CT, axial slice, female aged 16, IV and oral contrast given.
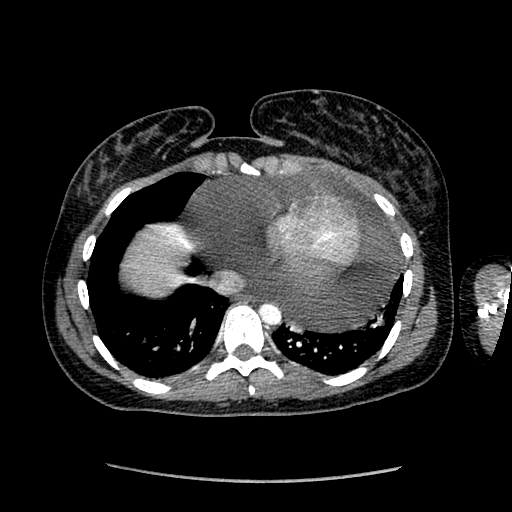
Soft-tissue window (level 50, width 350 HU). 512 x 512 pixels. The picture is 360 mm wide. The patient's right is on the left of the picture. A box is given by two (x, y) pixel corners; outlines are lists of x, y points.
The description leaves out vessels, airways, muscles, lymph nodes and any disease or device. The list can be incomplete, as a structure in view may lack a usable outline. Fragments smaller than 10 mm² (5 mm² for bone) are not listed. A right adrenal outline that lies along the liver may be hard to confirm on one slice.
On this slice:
- Right breast: outline (181, 107) (202, 107) (212, 115) (214, 127) (203, 140) (163, 167) (121, 183) (88, 219) (73, 223) (62, 217) (62, 205) (74, 174) (106, 138) (135, 120)
- Right lung: outline (180, 172) (201, 174) (203, 179) (178, 214) (169, 219) (143, 223) (132, 233) (116, 266) (117, 292) (135, 312) (148, 303) (169, 300) (189, 285) (208, 288) (227, 304) (213, 341) (200, 359) (146, 373) (134, 363) (121, 361) (102, 339) (90, 304) (88, 277) (96, 241) (114, 211) (132, 194) with a hole (194, 316) (198, 318) (194, 331) (195, 348) (188, 354) (187, 327) with a hole (180, 339) (184, 340) (183, 347) (174, 355) (171, 348) with a hole (153, 345) (161, 347) (154, 353) (150, 351)
- Liver: outline (154, 222) (169, 222) (178, 226) (190, 243) (190, 260) (186, 275) (179, 287) (163, 298) (137, 295) (125, 288) (118, 276) (122, 258) (133, 236) (141, 228)
- Esophagus: (230, 293)-(252, 302)
- Vertebral canal: (234, 345)-(253, 360)
- Left breast: outline (302, 89) (338, 91) (364, 98) (391, 111) (413, 128) (432, 152) (443, 175) (446, 203) (442, 211) (429, 217) (416, 215) (387, 187) (363, 173) (326, 159) (291, 151) (261, 138) (250, 121) (256, 101) (269, 94)
- Heart: outline (312, 192) (330, 192) (341, 196) (354, 210) (360, 225) (360, 246) (356, 256) (344, 270) (324, 279) (305, 279) (287, 271) (274, 256) (266, 233) (268, 218) (277, 206)
- Left lung: outline (399, 280) (401, 298) (393, 324) (383, 344) (373, 355) (350, 370) (335, 375) (316, 371) (286, 357) (272, 339) (273, 332) (281, 325) (297, 333) (342, 332) (361, 328) (368, 323) (375, 327) (382, 321) (383, 309) (390, 292)
- Bone: (77, 281)-(88, 308); (82, 236)-(95, 259); outline (94, 336) (97, 336) (99, 338) (118, 368) (112, 366) (99, 352) (93, 342); outline (128, 187) (130, 189) (128, 194) (109, 214) (107, 214) (105, 212) (105, 209) (110, 200) (117, 193) (124, 188); (134, 379)-(169, 394); outline (230, 354) (242, 361) (248, 360) (251, 357) (261, 356) (266, 361) (274, 362) (283, 375) (279, 378) (266, 368) (255, 367) (245, 376) (242, 375) (236, 368) (231, 367) (220, 372) (212, 379) (208, 379) (206, 376) (212, 365) (215, 363) (222, 362); (223, 305)-(264, 352); (241, 163)-(259, 175); (248, 386)-(254, 394); outline (359, 367) (365, 369) (364, 373) (354, 381) (347, 384) (333, 386) (324, 381) (346, 374); outline (376, 194) (382, 196) (391, 204) (394, 209) (393, 215) (386, 213) (379, 206) (374, 197); outline (397, 321) (400, 323) (400, 330) (398, 336) (387, 353) (380, 357) (379, 355) (384, 343); (400, 233)-(413, 256); (403, 270)-(413, 295)
- Body surface (skin): outline (301, 89) (334, 90) (370, 100) (397, 115) (424, 140) (439, 164) (447, 188) (449, 247) (451, 263) (457, 273) (485, 256) (499, 254) (511, 257) (510, 301) (489, 356) (484, 360) (477, 359) (457, 337) (440, 367) (421, 385) (376, 401) (303, 415) (196, 417) (172, 412) (124, 411) (108, 407) (84, 393) (56, 361) (42, 316) (42, 274) (46, 253) (64, 194) (80, 164) (98, 144) (122, 126) (170, 108) (199, 106) (216, 119) (214, 126) (218, 133) (242, 136) (250, 129) (256, 100) (276, 92)